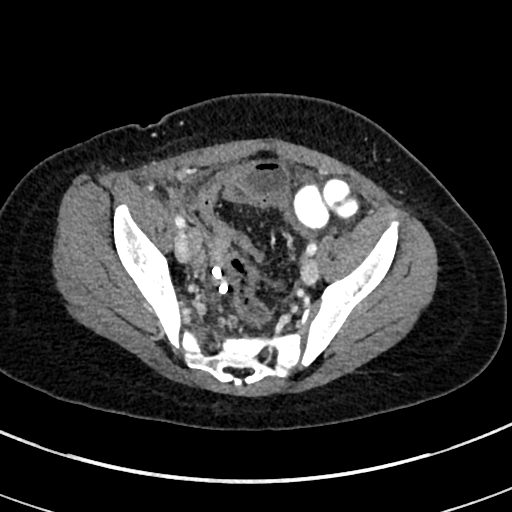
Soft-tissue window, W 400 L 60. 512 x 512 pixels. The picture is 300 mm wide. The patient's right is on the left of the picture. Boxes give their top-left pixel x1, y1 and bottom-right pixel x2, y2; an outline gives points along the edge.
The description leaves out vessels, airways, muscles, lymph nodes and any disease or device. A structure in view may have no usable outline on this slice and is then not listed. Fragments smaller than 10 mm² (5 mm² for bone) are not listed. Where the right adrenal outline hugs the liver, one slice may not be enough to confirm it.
Transverse CT slice, male, 7 years old, with contrast.
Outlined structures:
[{"structure": "large intestine", "location": ["outline [203, 187, 213, 190, 218, 195, 213, 207, 215, 215, 243, 231, 264, 254, 255, 297, 271, 314, 271, 319, 259, 330, 243, 324, 236, 314, 230, 284, 221, 266, 231, 241, 205, 223, 198, 215, 196, 194]", "outline [290, 198, 291, 210, 295, 218, 305, 226, 318, 233, 318, 235, 314, 239, 308, 240, 304, 238, 294, 230, 284, 219, 283, 213]"], "area": "15.1 cm²"},
{"structure": "small intestine", "location": ["outline [260, 158, 287, 160, 342, 179, 359, 199, 358, 212, 351, 218, 343, 219, 330, 211, 327, 224, 322, 228, 313, 228, 298, 218, 293, 209, 292, 195, 282, 209, 260, 208, 226, 200, 206, 183, 221, 170]", "x1=208 y1=231 x2=229 y2=265"], "area": "23.9 cm²"},
{"structure": "bones", "location": ["outline [123, 204, 135, 224, 167, 262, 180, 316, 178, 347, 168, 338, 154, 309, 118, 255, 114, 239, 114, 215, 116, 208]", "outline [186, 332, 195, 339, 199, 353, 205, 358, 217, 356, 224, 350, 223, 345, 229, 339, 265, 341, 297, 334, 299, 336, 299, 357, 295, 364, 284, 369, 286, 371, 284, 376, 265, 375, 251, 383, 245, 380, 255, 372, 251, 366, 225, 365, 221, 370, 241, 382, 238, 385, 233, 379, 223, 382, 206, 370, 188, 365, 186, 354, 189, 352, 182, 344] with a hole [268, 343, 274, 345, 279, 352, 278, 365, 274, 371, 259, 364, 253, 358]", "outline [394, 221, 397, 222, 397, 241, 386, 273, 379, 283, 352, 308, 324, 349, 309, 364, 304, 365, 301, 362, 306, 350, 310, 325, 320, 309, 324, 290, 357, 268]"]},
{"structure": "skin surface", "location": ["outline [257, 91, 317, 96, 361, 113, 417, 158, 471, 217, 495, 253, 510, 307, 503, 338, 488, 365, 468, 383, 440, 399, 356, 421, 286, 431, 212, 431, 135, 419, 56, 401, 1, 375, 0, 207, 19, 180, 46, 157, 106, 130, 148, 124, 178, 108, 207, 98]"]}]